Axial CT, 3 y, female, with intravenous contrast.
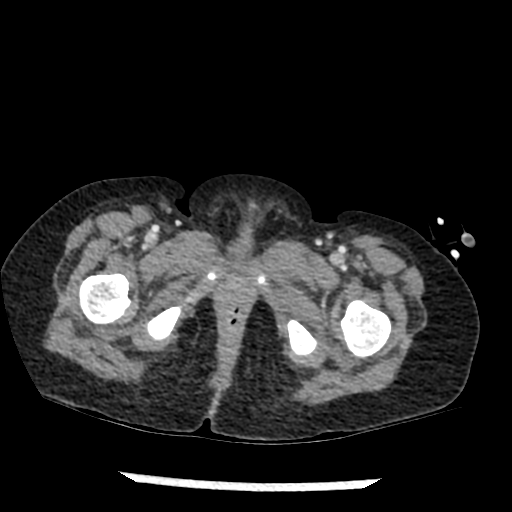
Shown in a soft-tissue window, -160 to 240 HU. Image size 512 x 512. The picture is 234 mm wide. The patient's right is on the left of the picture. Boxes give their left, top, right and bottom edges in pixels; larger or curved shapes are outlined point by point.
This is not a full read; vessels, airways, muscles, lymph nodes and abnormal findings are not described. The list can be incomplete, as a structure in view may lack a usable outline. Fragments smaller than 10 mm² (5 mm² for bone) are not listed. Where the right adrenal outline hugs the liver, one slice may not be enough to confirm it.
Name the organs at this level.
Right proximal femur, rectum and left proximal femur.
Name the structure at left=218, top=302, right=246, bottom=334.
Rectum.
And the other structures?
- Right proximal femur: left=79, top=274, right=130, bottom=323
- Left proximal femur: left=341, top=300, right=390, bottom=356
- Other bones: left=147, top=307, right=180, bottom=339; left=287, top=320, right=316, bottom=354
- Skin surface: outline (227, 174) (258, 175) (282, 182) (297, 191) (318, 215) (325, 218) (359, 211) (395, 220) (453, 256) (474, 300) (479, 329) (467, 380) (452, 402) (426, 417) (371, 431) (330, 433) (293, 443) (255, 444) (212, 431) (171, 435) (116, 423) (57, 403) (40, 390) (20, 353) (1, 301) (1, 260) (24, 232) (60, 199) (93, 182) (156, 176) (193, 186)